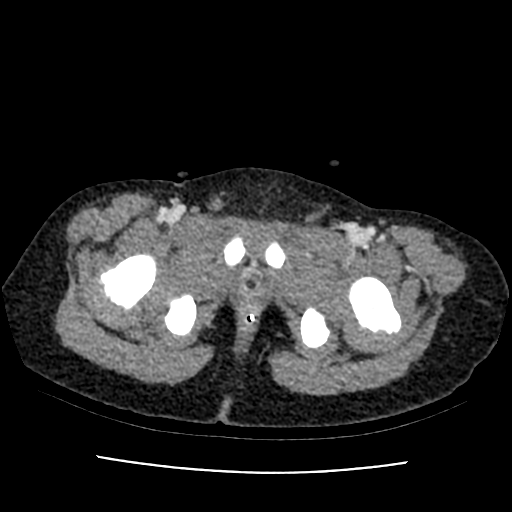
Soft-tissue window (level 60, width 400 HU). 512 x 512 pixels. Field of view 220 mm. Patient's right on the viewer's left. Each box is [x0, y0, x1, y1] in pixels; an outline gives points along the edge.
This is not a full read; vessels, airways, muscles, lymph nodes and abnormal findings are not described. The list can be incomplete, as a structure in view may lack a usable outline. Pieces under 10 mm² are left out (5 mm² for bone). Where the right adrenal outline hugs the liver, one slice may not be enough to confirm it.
Axial CT image, 3-year-old male, IV contrast given.
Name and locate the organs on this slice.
| Label | Position |
|---|---|
| Rectum | [237, 303, 260, 331] |
| Bone | [100, 254, 156, 310]; [164, 295, 196, 335]; [224, 237, 245, 265]; [265, 242, 285, 268]; [300, 308, 329, 347]; [349, 277, 401, 334] |
| Body surface (skin) | outline 242,167 288,172 330,186 372,206 427,214 480,242 503,271 510,284 511,295 490,351 469,377 435,403 380,421 319,429 254,429 191,424 114,409 48,381 26,363 1,302 1,286 39,228 59,205 81,190 105,182 172,179 |